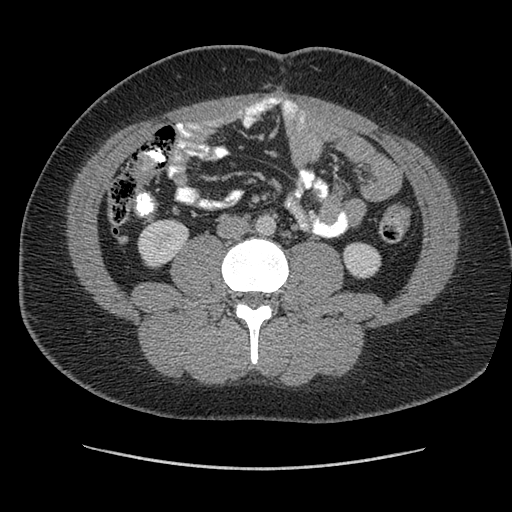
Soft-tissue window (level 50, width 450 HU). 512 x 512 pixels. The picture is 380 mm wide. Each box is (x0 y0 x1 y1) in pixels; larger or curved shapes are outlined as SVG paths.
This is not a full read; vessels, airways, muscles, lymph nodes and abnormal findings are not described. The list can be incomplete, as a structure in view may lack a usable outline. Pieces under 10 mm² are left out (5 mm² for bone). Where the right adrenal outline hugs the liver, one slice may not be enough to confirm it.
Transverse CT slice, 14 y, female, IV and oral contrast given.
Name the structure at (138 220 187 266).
Right kidney.
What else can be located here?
Large intestine: outline M168 123L175 128V140L169 157L128 207L121 226L122 239L117 240L112 237L109 225L107 193L110 184L136 149L153 132Z; (378 203 411 242); about 23.0 cm² on this slice
Small intestine: (134 192 157 216); outline M267 96L286 98L371 143L400 166L402 179L399 190L383 201L370 203L359 223L349 231L327 238L306 233L285 204L294 187L297 170L288 151L282 109L274 105L266 109L254 125L231 123L209 139L210 144L226 148L229 152L227 157L213 160L191 158L187 162L186 182L192 191L204 198L220 199L242 189L244 192L240 199L233 206L221 210L196 209L180 203L165 171L176 144L175 124L226 117Z; about 82.6 cm² on this slice
Left kidney: (343 242 380 277); about 5.8 cm² on this slice
Skeleton: outline M254 238L276 245L285 257L288 272L285 281L278 288L279 290L272 292L233 290L223 278L222 263L228 252L238 244Z; outline M241 304L246 305L253 310L257 309L262 305H266L271 310V315L267 319H265L259 327L257 343L258 355L257 361L255 363L252 362L250 357V331L248 325L243 318L238 317L236 314L237 307Z
Outer skin contour: outline M220 44L253 46L275 52L321 46L359 54L410 80L451 118L491 183L511 240L509 297L491 354L476 378L433 401L364 419L334 423L179 419L146 413L104 399L68 378L41 352L20 312L18 263L24 213L47 160L82 113L120 81L172 54Z